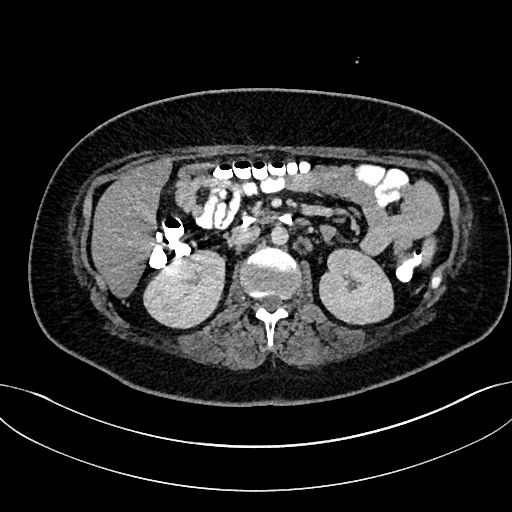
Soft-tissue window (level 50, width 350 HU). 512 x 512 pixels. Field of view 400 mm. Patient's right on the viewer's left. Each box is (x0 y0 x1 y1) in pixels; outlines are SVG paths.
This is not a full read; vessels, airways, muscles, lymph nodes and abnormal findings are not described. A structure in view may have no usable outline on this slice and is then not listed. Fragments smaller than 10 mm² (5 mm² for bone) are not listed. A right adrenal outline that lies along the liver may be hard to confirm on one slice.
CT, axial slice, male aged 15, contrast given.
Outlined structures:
The vertebral canal is at (262 295 281 310). Liver at outline M165 160L171 162V169L159 192L153 247L131 293L126 297H117L92 259L91 241L97 204L105 191L120 178Z. Spleen at (422 235 438 267). Duodenum at outline M258 210H274L279 212L300 214L305 216L311 222V224L292 225L285 222H262L255 223L240 233L233 234L229 231L231 225L240 216Z. Small bowel: outline M198 163L214 164L208 175L230 181H265L269 175H304L316 164L356 167L373 164L386 169L396 168L408 175L410 184L422 178L428 181L439 198L443 215L434 232L414 240L412 246L400 254L395 253L392 241L375 256L360 247L368 230L361 206L321 191L283 188L244 196L239 199V206L224 229L202 227L190 211H184L175 201L179 169Z; (319 224 335 241). Large bowel at outline M167 214H173L181 221L183 226V234L178 238V240L181 243L189 246L191 251L186 255L170 261L163 267L155 268L150 265L149 260L156 242V230L162 219Z; (212 159 311 179); (395 246 422 282). The right kidney is at outline M199 251L213 252L224 262L220 297L211 313L201 322L185 328L165 325L147 310L143 300L144 292L150 282L167 266Z. Left kidney at outline M336 249L354 250L371 258L379 266L389 282L393 298V308L387 317L367 324L348 323L326 307L319 293L320 279L329 270L327 261Z. The bone is at (248 248 295 270); (251 292 265 296); outline M261 307L270 314H272L279 308H282L287 312V315L285 317L279 318L274 324L271 345H268V337L265 323L256 317V312Z; (432 278 439 285). Body surface (skin) at outline M230 88H290L377 98L424 112L466 140L487 167L510 227V296L495 326L471 347L400 381L342 399L289 407H214L142 393L71 356L53 343L42 330L32 307L28 258L40 203L62 159L89 132L127 110L182 94Z.